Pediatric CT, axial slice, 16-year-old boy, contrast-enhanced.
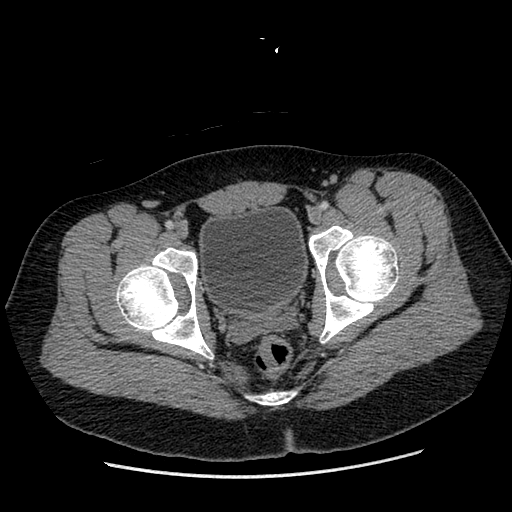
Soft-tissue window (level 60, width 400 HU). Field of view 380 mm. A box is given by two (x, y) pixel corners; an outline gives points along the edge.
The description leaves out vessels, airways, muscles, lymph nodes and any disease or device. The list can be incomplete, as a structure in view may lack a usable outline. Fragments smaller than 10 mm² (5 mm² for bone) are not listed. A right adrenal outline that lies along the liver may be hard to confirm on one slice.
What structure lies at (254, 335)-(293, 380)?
Rectum.
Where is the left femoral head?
Outline (364, 235) (375, 236) (388, 242) (397, 259) (397, 279) (390, 291) (376, 301) (361, 301) (351, 297) (336, 264) (341, 249) (351, 240).
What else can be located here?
Urinary bladder: outline (274, 207) (288, 211) (297, 222) (305, 251) (305, 270) (300, 287) (282, 304) (267, 311) (223, 307) (210, 296) (204, 282) (201, 253) (204, 226) (217, 217)
Right femoral head: outline (143, 267) (161, 269) (167, 276) (177, 301) (177, 309) (171, 319) (153, 329) (140, 329) (130, 324) (120, 311) (117, 302) (117, 292) (126, 274)
Other bones: (114, 278)-(122, 290); outline (169, 248) (192, 252) (195, 255) (197, 261) (195, 312) (201, 335) (210, 351) (210, 356) (180, 345) (160, 341) (151, 332) (167, 324) (178, 309) (178, 301) (168, 276) (161, 268) (152, 264) (159, 253); (247, 389)-(297, 405); outline (334, 226) (348, 230) (353, 237) (340, 249) (335, 260) (337, 271) (345, 284) (347, 294) (355, 300) (371, 302) (373, 308) (369, 313) (348, 324) (323, 343) (320, 341) (320, 335) (326, 322) (326, 295) (316, 260) (310, 249) (310, 239) (312, 236)
Outer skin contour: outline (262, 144) (299, 146) (348, 156) (421, 154) (445, 166) (468, 188) (511, 257) (510, 293) (499, 332) (471, 392) (436, 418) (373, 445) (350, 451) (287, 455) (234, 465) (142, 453) (67, 425) (53, 411) (32, 379) (8, 318) (10, 292) (26, 249) (39, 226) (57, 208) (76, 198) (125, 186) (192, 156)